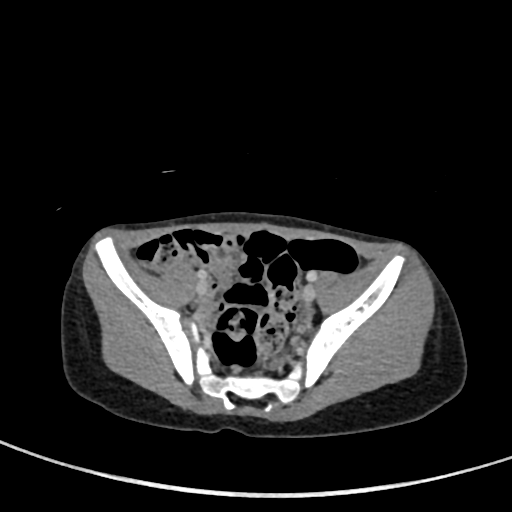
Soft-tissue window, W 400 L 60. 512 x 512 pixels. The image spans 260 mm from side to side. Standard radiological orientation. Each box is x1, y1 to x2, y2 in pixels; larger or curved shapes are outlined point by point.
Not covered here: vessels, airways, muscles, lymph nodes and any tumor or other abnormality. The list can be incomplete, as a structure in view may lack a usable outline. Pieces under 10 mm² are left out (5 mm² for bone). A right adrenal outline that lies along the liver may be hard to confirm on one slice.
Pediatric CT, axial slice, girl, 4 years old, contrast given.
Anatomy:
| Organ or tissue | Where |
|---|---|
| Small intestine | outline [181, 228, 267, 229, 286, 240, 285, 250, 264, 270, 268, 304, 258, 315, 253, 332, 211, 330, 199, 325, 198, 310, 207, 291, 208, 273, 200, 267, 197, 254, 184, 250, 172, 235, 172, 231] |
| Large intestine | outline [167, 233, 171, 235, 184, 252, 192, 252, 196, 255, 198, 260, 197, 265, 179, 261, 166, 271, 159, 273, 145, 269, 138, 263, 134, 254, 135, 249, 141, 244]; outline [291, 238, 341, 240, 356, 250, 359, 264, 347, 274, 308, 271, 304, 276, 307, 282, 302, 289, 299, 315, 283, 349, 276, 355, 265, 355, 256, 367, 235, 374, 216, 358, 211, 334, 217, 330, 247, 335, 256, 331, 260, 315, 270, 305, 266, 270, 286, 251] |
| Skeleton | outline [108, 237, 111, 239, 122, 265, 139, 289, 156, 304, 172, 309, 179, 314, 181, 330, 185, 334, 191, 352, 193, 373, 191, 383, 186, 383, 176, 369, 160, 335, 149, 318, 108, 275, 95, 247, 99, 241]; x1=192 y1=324 x2=197 y2=339; outline [200, 348, 207, 356, 207, 363, 210, 369, 209, 374, 216, 378, 222, 380, 227, 378, 263, 378, 279, 382, 288, 379, 296, 368, 299, 367, 300, 375, 296, 380, 299, 388, 295, 396, 286, 402, 282, 401, 274, 391, 268, 391, 258, 397, 245, 397, 228, 389, 224, 392, 224, 395, 233, 405, 231, 409, 228, 409, 224, 405, 224, 401, 221, 397, 211, 395, 203, 389, 200, 382, 202, 376, 197, 369, 197, 353]; x1=266 y1=406 x2=271 y2=411; outline [396, 256, 402, 257, 403, 261, 397, 279, 384, 302, 348, 336, 316, 380, 306, 386, 306, 357, 322, 323, 332, 314, 354, 302] |
| Outer skin contour | outline [227, 211, 297, 217, 343, 230, 392, 238, 414, 248, 441, 282, 459, 322, 466, 354, 466, 376, 458, 393, 438, 410, 410, 423, 364, 433, 310, 439, 273, 439, 232, 432, 203, 433, 155, 427, 116, 416, 77, 394, 68, 383, 62, 366, 60, 314, 70, 271, 86, 241, 98, 230, 113, 224, 179, 220] |